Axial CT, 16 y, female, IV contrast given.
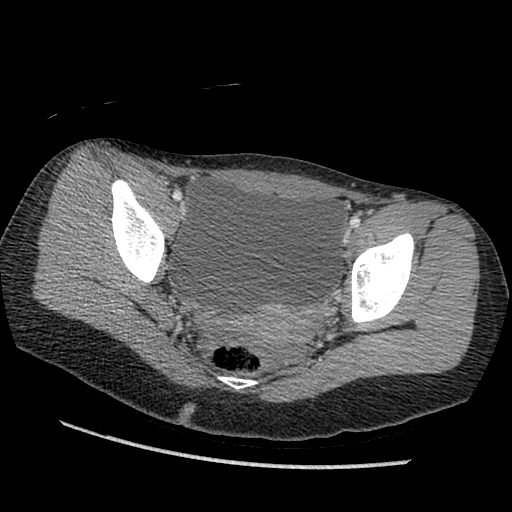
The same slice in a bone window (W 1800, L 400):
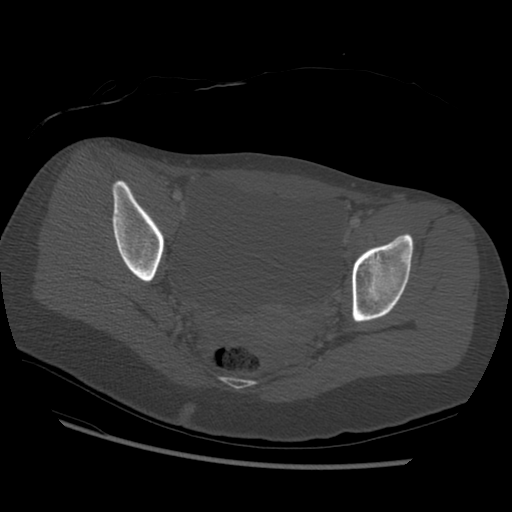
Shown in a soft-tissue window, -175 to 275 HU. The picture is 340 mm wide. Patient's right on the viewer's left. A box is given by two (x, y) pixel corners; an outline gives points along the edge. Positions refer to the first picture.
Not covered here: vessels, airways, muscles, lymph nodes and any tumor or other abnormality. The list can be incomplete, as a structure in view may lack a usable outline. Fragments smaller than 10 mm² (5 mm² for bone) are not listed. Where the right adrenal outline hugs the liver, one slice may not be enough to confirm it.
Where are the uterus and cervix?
Outline (267, 303) (292, 307) (304, 314) (309, 320) (310, 324) (305, 333) (290, 346) (275, 350) (264, 349) (245, 339) (234, 337) (230, 333) (228, 324) (232, 320) (252, 314); 11.7 cm².
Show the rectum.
At (211, 344)-(261, 377); 6.1 cm².
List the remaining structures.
- Urinary bladder: outline (200, 174) (227, 182) (245, 194) (252, 191) (275, 194) (298, 203) (345, 200) (347, 217) (341, 239) (342, 272) (331, 293) (321, 301) (304, 305) (264, 302) (251, 312) (238, 316) (194, 307) (178, 298) (168, 280) (168, 263) (186, 209) (187, 182); 84.7 cm²
- Bones: outline (117, 180) (123, 180) (129, 186) (136, 201) (151, 216) (164, 236) (161, 260) (155, 275) (148, 282) (139, 279) (127, 268) (115, 244) (111, 220) (113, 213) (111, 189); outline (221, 376) (244, 380) (253, 380) (256, 383) (240, 388) (235, 388) (219, 379) (219, 377); outline (405, 233) (412, 237) (413, 251) (410, 273) (403, 293) (384, 316) (364, 322) (354, 321) (351, 316) (351, 271) (354, 262) (367, 249) (386, 244)
- Skin surface: outline (92, 138) (116, 138) (178, 154) (234, 155) (249, 152) (295, 158) (364, 180) (433, 194) (458, 205) (490, 239) (509, 287) (509, 298) (495, 344) (475, 386) (457, 405) (401, 425) (282, 443) (220, 437) (160, 421) (29, 354) (16, 342) (1, 296) (1, 232) (45, 164) (68, 146)